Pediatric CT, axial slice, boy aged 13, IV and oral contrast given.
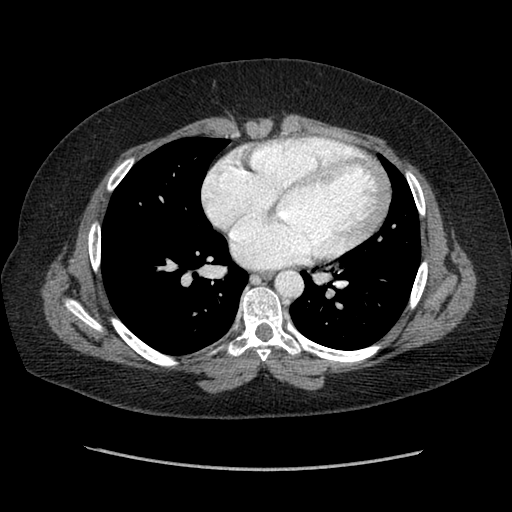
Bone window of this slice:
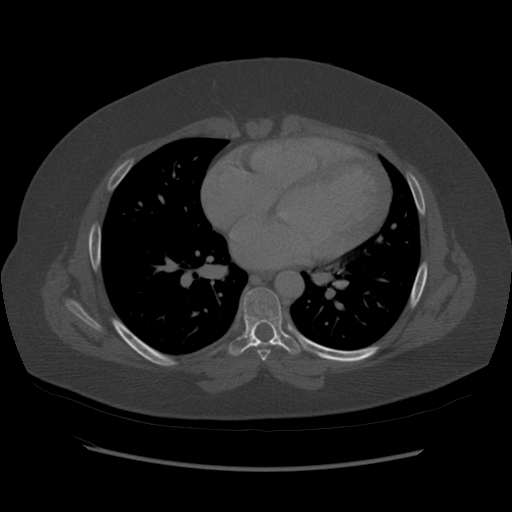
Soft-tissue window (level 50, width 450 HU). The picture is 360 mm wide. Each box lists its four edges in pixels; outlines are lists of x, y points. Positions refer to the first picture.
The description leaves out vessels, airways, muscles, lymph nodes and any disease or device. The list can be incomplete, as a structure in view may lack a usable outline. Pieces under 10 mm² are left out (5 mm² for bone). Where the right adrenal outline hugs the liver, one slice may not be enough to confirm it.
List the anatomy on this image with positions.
The spinal canal is at left=255, top=324, right=272, bottom=339. The right lung is at outline (183, 138) (218, 138) (227, 142) (205, 170) (199, 188) (199, 203) (211, 228) (225, 239) (229, 260) (245, 272) (247, 281) (227, 330) (194, 351) (175, 354) (149, 345) (114, 310) (102, 275) (102, 226) (110, 199) (126, 175) (149, 154) with a hole (166, 255) (186, 269) (198, 267) (207, 255) (212, 255) (216, 263) (227, 264) (230, 272) (223, 282) (216, 280) (213, 288) (208, 280) (196, 276) (189, 288) (183, 288) (179, 284) (181, 270) (153, 272) (153, 266) (162, 265) with a hole (219, 291) (223, 294) (219, 304) (215, 298). Left lung: outline (382, 158) (397, 169) (409, 187) (419, 223) (419, 264) (399, 316) (378, 339) (357, 349) (329, 347) (307, 337) (296, 326) (290, 307) (303, 294) (306, 287) (304, 275) (307, 275) (316, 286) (325, 287) (323, 296) (327, 300) (332, 300) (338, 310) (344, 309) (344, 305) (334, 297) (338, 290) (344, 290) (350, 283) (345, 277) (349, 254) (372, 237) (379, 244) (384, 239) (379, 232) (390, 211) (394, 191). Heart: outline (289, 135) (326, 137) (356, 146) (380, 164) (390, 185) (389, 203) (378, 227) (351, 249) (315, 267) (282, 269) (252, 260) (212, 223) (201, 200) (207, 173) (227, 152) (248, 142). Esophagus: left=260, top=272, right=276, bottom=280. Bones at outline (71, 300) (76, 302) (100, 326) (100, 328) (96, 329) (92, 327) (76, 315) (66, 305) (66, 303); left=88, top=220, right=100, bottom=269; outline (130, 159) (133, 160) (131, 166) (118, 183) (112, 189) (108, 189) (107, 184) (112, 174) (120, 165); outline (113, 319) (119, 321) (133, 335) (150, 348) (168, 357) (175, 363) (171, 365) (162, 365) (145, 358) (133, 349) (122, 338) (114, 327) (112, 322); outline (262, 287) (270, 290) (277, 296) (281, 310) (281, 329) (299, 346) (299, 351) (296, 353) (291, 353) (281, 346) (270, 344) (250, 346) (236, 355) (229, 352) (230, 344) (241, 336) (246, 328) (242, 306) (244, 296) (248, 291) with a hole (262, 322) (267, 323) (272, 328) (273, 336) (267, 342) (263, 342) (255, 335) (256, 327); left=257, top=349, right=270, bottom=360; outline (288, 323) (298, 333) (308, 340) (334, 350) (356, 351) (372, 346) (377, 346) (378, 348) (374, 353) (368, 357) (353, 362) (328, 360) (320, 357) (312, 351) (305, 349) (295, 334) (288, 329); outline (408, 173) (410, 173) (417, 180) (421, 188) (425, 204) (425, 211) (423, 214) (419, 211) (416, 205) (406, 175); outline (424, 262) (427, 266) (426, 281) (419, 299) (416, 304) (412, 307) (410, 302) (412, 288) (418, 270). Skin surface: outline (258, 58) (295, 58) (328, 64) (401, 92) (434, 112) (473, 154) (499, 199) (511, 240) (510, 294) (488, 359) (477, 369) (444, 385) (388, 403) (338, 413) (253, 419) (194, 419) (139, 413) (87, 397) (32, 373) (18, 349) (2, 298) (1, 267) (16, 243) (22, 204) (42, 163) (78, 124) (121, 98) (199, 66).